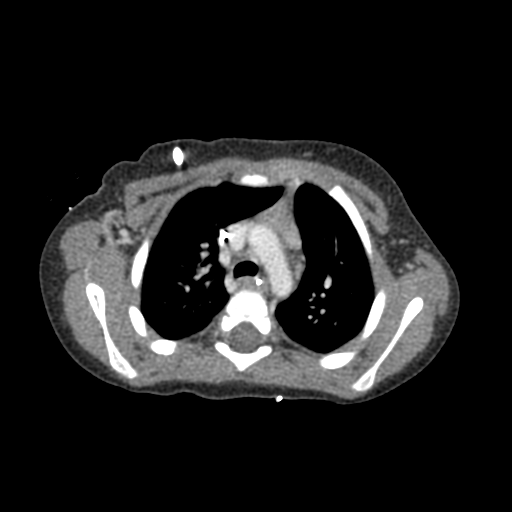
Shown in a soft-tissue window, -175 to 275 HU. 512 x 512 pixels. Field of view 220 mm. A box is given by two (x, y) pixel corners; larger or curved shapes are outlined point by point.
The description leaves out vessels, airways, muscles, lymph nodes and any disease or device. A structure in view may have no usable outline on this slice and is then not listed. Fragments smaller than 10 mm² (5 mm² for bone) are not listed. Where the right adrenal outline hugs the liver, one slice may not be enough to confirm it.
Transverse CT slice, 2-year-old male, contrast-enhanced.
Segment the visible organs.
Right lung: outline (222, 184) (241, 188) (278, 188) (280, 194) (270, 205) (251, 215) (221, 227) (217, 222) (213, 224) (216, 228) (216, 261) (207, 260) (212, 252) (210, 242) (204, 238) (198, 244) (198, 260) (189, 279) (199, 282) (214, 268) (217, 269) (223, 277) (225, 302) (200, 329) (180, 337) (165, 337) (149, 323) (142, 310) (144, 276) (150, 253) (170, 213) (183, 198) (197, 190) (217, 188) with a hole (178, 280) (187, 281) (192, 286) (188, 294) (175, 283). Spinal canal: outline (241, 322) (249, 322) (253, 324) (259, 336) (257, 346) (248, 352) (241, 352) (236, 350) (230, 342) (232, 329). Esophagus: (242, 276)-(269, 294). Thymus: outline (282, 197) (286, 197) (289, 202) (291, 217) (300, 240) (300, 247) (298, 249) (289, 248) (282, 240) (277, 229) (271, 223) (254, 218) (258, 214) (267, 210) (277, 203). Left lung at outline (307, 184) (324, 192) (349, 219) (367, 263) (373, 294) (359, 330) (328, 351) (318, 351) (291, 337) (276, 316) (276, 309) (298, 289) (306, 271) (308, 260) (296, 218) (296, 195) with a hole (327, 273) (332, 275) (334, 283) (325, 291) (321, 282). Bones: outline (89, 283) (94, 283) (98, 285) (104, 292) (104, 314) (107, 331) (113, 344) (121, 356) (135, 371) (136, 375) (133, 377) (129, 377) (118, 371) (110, 363) (103, 328) (96, 317) (86, 295) (86, 286); (129, 306)-(146, 336); (131, 241)-(147, 287); (150, 339)-(175, 355); outline (218, 342) (224, 343) (232, 351) (242, 354) (253, 353) (262, 346) (268, 346) (271, 350) (267, 355) (250, 364) (244, 369) (240, 370) (232, 361) (216, 349) (215, 345); outline (242, 290) (256, 292) (264, 300) (267, 308) (267, 316) (270, 322) (270, 329) (266, 334) (263, 334) (250, 321) (246, 320) (240, 321) (228, 331) (224, 331) (222, 329) (221, 322) (222, 318) (228, 315) (226, 310) (228, 304) (231, 299); (242, 175)-(266, 184); (320, 352)-(354, 369); outline (335, 186) (339, 186) (355, 206) (365, 226) (369, 238) (371, 250) (370, 253) (366, 249) (360, 234) (345, 208) (329, 193); outline (415, 297) (421, 298) (423, 302) (422, 308) (406, 326) (392, 348) (377, 367) (371, 385) (365, 389) (355, 389) (352, 386) (375, 364) (391, 342) (398, 330) (407, 305); (362, 291)-(385, 338). The skin surface is at outline (229, 137) (334, 142) (362, 152) (390, 175) (449, 264) (458, 289) (458, 308) (451, 331) (422, 370) (394, 389) (356, 403) (254, 397) (214, 399) (124, 389) (94, 376) (66, 351) (48, 318) (39, 280) (44, 246) (60, 219) (110, 169) (152, 146) (178, 139).